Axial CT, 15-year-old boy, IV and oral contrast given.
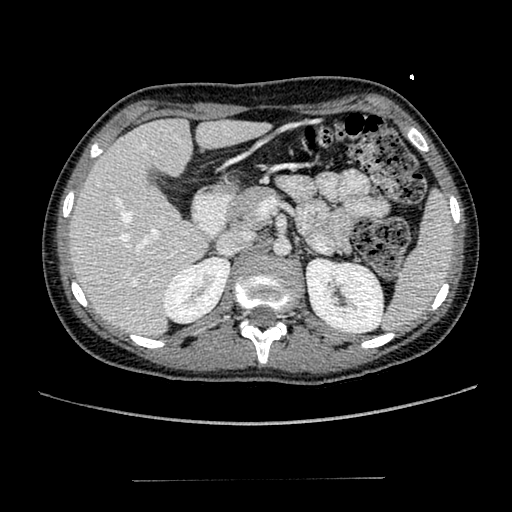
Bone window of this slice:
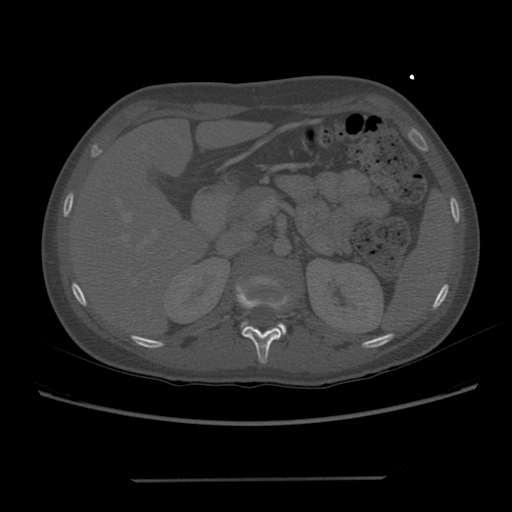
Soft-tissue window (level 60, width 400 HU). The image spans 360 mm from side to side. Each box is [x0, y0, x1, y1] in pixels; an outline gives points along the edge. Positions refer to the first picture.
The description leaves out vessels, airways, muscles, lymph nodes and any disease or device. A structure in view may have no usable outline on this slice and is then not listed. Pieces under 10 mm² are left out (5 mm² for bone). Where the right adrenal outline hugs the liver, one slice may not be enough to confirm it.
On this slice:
Liver: outline 170,118 188,121 192,154 177,176 166,173 150,161 143,166 143,173 179,215 207,238 208,248 202,257 169,279 163,295 167,329 156,336 141,336 106,322 93,309 72,271 69,225 80,188 106,151 132,130; [196, 119, 271, 148]; 103.6 cm². The right kidney is at outline 209,257 218,257 229,262 227,278 217,303 207,314 190,323 178,324 171,321 165,307 166,291 170,280 183,269; 15.2 cm². Duodenum at [191, 185, 235, 237]; 8.3 cm². Pancreas at outline 251,187 269,188 274,190 279,195 279,198 273,196 265,197 261,199 255,206 254,214 258,219 262,221 261,225 257,229 233,228 228,224 230,207 242,192; 6.1 cm². Spinal canal at [250, 306, 276, 327]. Small intestine at outline 350,168 367,178 371,193 386,202 389,211 382,217 359,216 350,220 346,234 351,253 326,255 308,243 299,232 294,200 276,183 275,178 300,174 314,177 321,172 342,172; 28.3 cm². The large intestine is at outline 350,112 377,114 396,128 408,150 419,162 427,182 425,195 420,202 401,205 376,195 370,177 342,154 346,140 336,140 318,152 306,146 302,139 304,126 332,128; outline 392,216 400,216 406,220 411,235 411,243 403,254 397,273 390,278 384,278 355,248 350,239 349,229 350,225 359,219 383,220; 42.9 cm². Left kidney at outline 316,258 356,264 373,273 383,296 381,321 376,328 364,332 343,331 327,324 315,313 308,292 306,267; 22.8 cm². The spleen is at outline 434,188 445,200 451,223 451,256 447,273 433,300 418,318 402,327 384,331 381,328 382,321 402,268 417,246 424,210; 24.3 cm². The bones are at [63, 193, 73, 215]; [72, 283, 86, 305]; [91, 145, 101, 156]; [131, 335, 162, 347]; outline 238,286 240,286 244,290 245,294 250,299 258,300 261,303 252,307 246,307 243,305 238,300 237,297 238,292 236,288; outline 244,322 253,326 261,332 264,332 279,323 285,326 285,332 278,339 274,340 270,344 267,359 265,362 259,360 254,343 242,334 241,325; [255, 276, 269, 283]; [269, 298, 285, 306]; outline 385,334 391,334 392,337 381,345 376,347 364,347 362,345 367,340; outline 413,128 418,131 423,137 427,146 425,150 421,149 409,138 408,133; outline 444,284 447,285 447,294 443,301 437,307 434,308 432,304 441,287; [450, 198, 459, 221]. Skin surface: outline 303,76 361,78 391,88 418,110 456,162 475,207 479,255 471,293 451,330 431,350 407,363 351,381 302,387 261,381 216,385 165,379 120,369 87,353 70,336 56,314 42,266 42,232 50,196 64,164 84,134 114,103 149,86 181,82 243,84.